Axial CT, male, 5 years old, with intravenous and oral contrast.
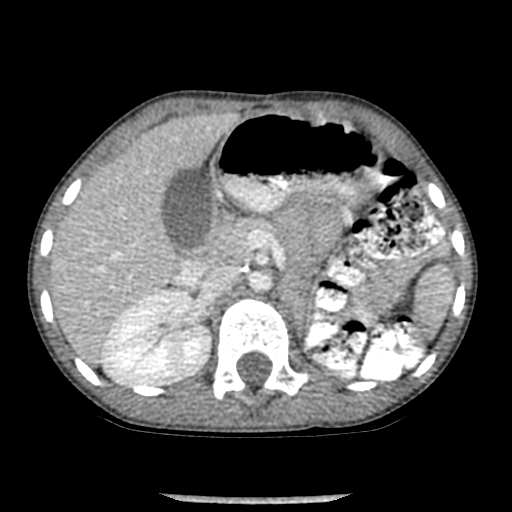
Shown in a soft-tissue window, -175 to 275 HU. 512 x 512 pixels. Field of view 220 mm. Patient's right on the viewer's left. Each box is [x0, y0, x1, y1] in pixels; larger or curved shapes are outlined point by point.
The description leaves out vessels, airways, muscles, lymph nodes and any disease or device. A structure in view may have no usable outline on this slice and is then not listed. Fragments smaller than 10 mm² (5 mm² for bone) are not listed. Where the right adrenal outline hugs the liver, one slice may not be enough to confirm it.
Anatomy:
Spinal canal: outline 250,351 262,352 267,355 271,361 271,371 269,376 264,381 258,384 245,383 241,379 237,371 237,364 239,359 246,352. Liver: outline 208,112 238,112 240,115 199,165 176,171 165,187 159,215 163,232 177,252 173,273 165,284 128,302 114,315 101,340 97,365 91,367 69,343 54,308 50,266 60,225 84,184 135,138 174,118; 38.7 cm². The gallbladder is at outline 191,168 209,173 212,186 211,208 207,233 200,245 193,249 180,249 170,241 164,227 163,202 166,191 177,173; 6.2 cm². The spleen is at outline 436,264 448,264 451,267 454,285 445,316 434,336 431,339 427,339 421,332 413,316 413,302 420,278 428,269; 4.1 cm². Stomach: outline 268,111 331,118 367,132 381,150 377,171 382,182 365,200 355,205 326,195 293,191 271,211 252,213 241,209 220,189 213,168 214,157 227,132 240,119; 24.4 cm². Pancreas: outline 242,219 266,220 272,225 272,231 262,232 258,230 251,230 247,232 243,237 245,251 253,258 253,262 250,265 245,267 235,264 223,264 219,260 219,255 235,225; 2.4 cm². Duodenum: outline 221,200 231,204 232,218 205,273 198,284 191,289 174,286 171,281 180,264 185,258 201,249 206,243 214,206; 3.6 cm². Small intestine: outline 294,193 307,193 337,201 344,213 343,231 311,283 301,308 298,326 280,296 279,284 286,266 286,251 275,222 281,204; outline 443,242 449,242 451,255 448,258 424,265 411,280 396,304 386,314 374,320 366,320 347,310 353,291 380,266 392,261 417,258; 15.7 cm². Large intestine at outline 388,153 397,156 415,172 445,227 446,235 419,255 381,263 351,291 345,310 372,324 391,314 407,314 426,351 412,370 394,381 343,379 319,370 305,357 301,345 304,308 308,294 336,244 366,202 385,183 379,171; 30.6 cm². The right kidney is at outline 161,289 176,289 190,296 211,336 209,357 197,372 167,385 128,386 116,383 106,374 101,362 106,335 124,308; 15.3 cm². The bones are at [40, 230, 52, 255]; [40, 291, 53, 321]; [62, 179, 80, 204]; [75, 358, 100, 384]; [133, 386, 162, 396]; outline 245,299 269,304 280,315 288,335 288,365 296,373 308,376 294,394 288,395 280,389 271,390 265,386 271,373 272,361 262,351 251,350 243,353 236,362 236,371 244,384 243,388 237,391 227,390 221,399 214,395 222,318 229,307; [349, 381, 375, 391]; [413, 354, 435, 376]; [427, 183, 444, 208]; [450, 230, 464, 255]; [453, 284, 464, 315]. The skin surface is at outline 181,90 255,94 323,90 355,96 398,120 437,167 455,194 471,231 477,262 476,294 467,329 454,355 437,378 407,404 375,421 343,428 271,433 165,430 131,424 110,415 86,398 57,367 36,328 27,291 30,245 43,207 66,171 113,122 151,98.